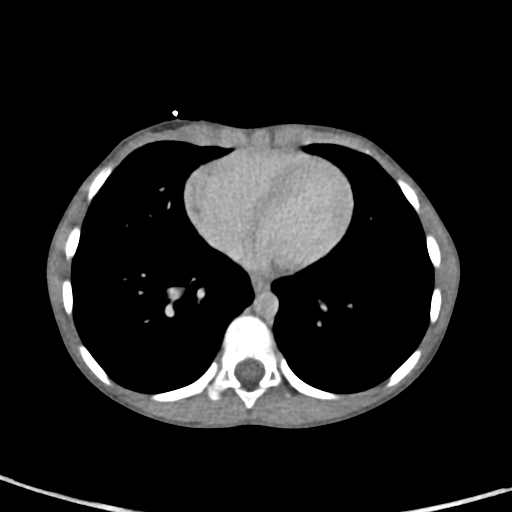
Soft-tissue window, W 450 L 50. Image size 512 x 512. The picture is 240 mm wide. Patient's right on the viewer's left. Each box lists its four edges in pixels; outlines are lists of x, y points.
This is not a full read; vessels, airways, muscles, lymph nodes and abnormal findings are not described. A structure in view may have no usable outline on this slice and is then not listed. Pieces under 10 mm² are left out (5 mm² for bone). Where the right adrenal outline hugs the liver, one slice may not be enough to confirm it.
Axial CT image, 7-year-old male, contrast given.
Outlined structures:
Spinal canal: left=236, top=360, right=262, bottom=383
Right lung: outline (155, 142) (184, 142) (200, 148) (212, 146) (224, 150) (190, 171) (183, 181) (181, 201) (197, 235) (247, 275) (253, 298) (225, 326) (211, 362) (196, 379) (174, 389) (148, 393) (115, 381) (84, 344) (74, 322) (72, 261) (94, 197) (133, 152) with a hole (193, 275) (197, 280) (174, 303) (176, 314) (166, 318) (163, 315) (163, 306) (167, 302) (164, 289) (169, 285) (186, 285) with a hole (200, 285) (207, 291) (198, 306) (195, 290)
Left lung: outline (313, 144) (347, 148) (368, 156) (379, 165) (416, 214) (433, 269) (429, 318) (417, 346) (384, 379) (366, 389) (348, 393) (327, 391) (301, 379) (288, 364) (274, 334) (280, 299) (272, 290) (272, 284) (308, 270) (315, 272) (322, 260) (335, 258) (332, 252) (348, 233) (354, 217) (356, 203) (346, 172) (331, 159) (310, 152) (307, 148) with a hole (316, 297) (327, 303) (329, 316) (321, 313)
Heart: outline (258, 148) (288, 149) (321, 158) (341, 172) (352, 194) (349, 222) (336, 243) (309, 264) (280, 275) (252, 271) (211, 245) (192, 222) (184, 201) (186, 182) (195, 170) (232, 152)
Esophagus: left=252, top=276, right=268, bottom=291
Bones: left=62, top=281, right=72, bottom=312; left=65, top=228, right=79, bottom=256; outline (81, 347) (83, 347) (89, 353) (102, 369) (109, 383) (102, 381) (90, 369) (82, 357) (80, 352); left=88, top=168, right=110, bottom=197; outline (213, 363) (216, 364) (216, 371) (200, 392) (172, 401) (159, 401) (154, 399) (153, 397) (156, 395) (177, 390) (192, 384) (198, 380); outline (243, 316) (257, 318) (265, 325) (269, 333) (270, 349) (275, 358) (276, 370) (279, 375) (278, 383) (266, 387) (250, 407) (246, 406) (236, 390) (230, 386) (219, 389) (216, 399) (212, 399) (209, 394) (209, 389) (214, 385) (222, 369) (228, 329) (236, 319) with a hole (247, 356) (260, 360) (265, 368) (265, 374) (260, 382) (261, 386) (253, 392) (240, 390) (238, 388) (239, 382) (233, 374) (235, 365); outline (283, 359) (290, 370) (301, 381) (313, 388) (332, 394) (335, 397) (329, 399) (317, 398) (299, 391) (290, 383) (283, 373) (281, 368) (281, 361); outline (416, 351) (419, 352) (419, 357) (413, 367) (399, 381) (393, 385) (388, 385) (392, 375); left=399, top=181, right=419, bottom=209; left=427, top=236, right=440, bottom=266; left=430, top=289, right=440, bottom=321
Skin surface: outline (172, 120) (201, 120) (242, 127) (309, 124) (341, 130) (372, 144) (414, 182) (453, 242) (459, 280) (451, 314) (434, 353) (404, 388) (370, 409) (324, 425) (204, 428) (175, 425) (144, 415) (109, 395) (84, 373) (66, 344) (48, 292) (47, 261) (54, 233) (82, 185) (121, 144) (147, 128)